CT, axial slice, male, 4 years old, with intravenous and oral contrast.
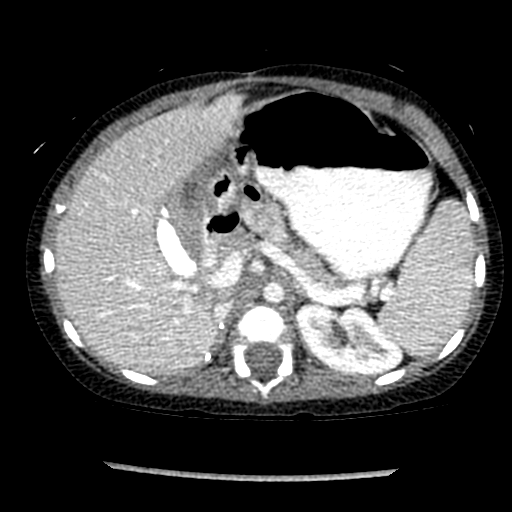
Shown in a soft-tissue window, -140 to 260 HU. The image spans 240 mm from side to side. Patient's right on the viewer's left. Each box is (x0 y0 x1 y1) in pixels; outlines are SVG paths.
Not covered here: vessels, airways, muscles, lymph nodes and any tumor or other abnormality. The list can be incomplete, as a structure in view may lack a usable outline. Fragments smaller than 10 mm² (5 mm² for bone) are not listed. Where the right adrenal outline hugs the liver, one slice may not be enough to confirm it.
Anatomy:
| Organ or tissue | Where |
|---|---|
| Liver | outline M226 94L243 96L231 135L163 191L153 217L161 258L174 278L197 286V291L191 295L212 318L213 339L198 362L177 370L143 369L113 363L81 336L62 300L57 273L62 220L86 170L122 136L150 119L194 104L206 106Z |
| Small intestine | outline M205 163L210 171L203 180L200 196L206 208L198 250L202 274L195 279H186L177 276L162 257L156 216L163 195L184 176Z; outline M247 182L255 183L268 198L274 200L279 206L287 234L285 240L266 239L254 232L245 223L240 212L239 199L243 187Z |
| Duodenum | outline M235 210L239 212V224L233 231L228 233L220 240L217 247L216 259L214 264L211 267H206L203 265L201 258L206 223L210 218L216 214L225 215Z |
| Stomach | outline M296 88L338 94L380 110L412 130L433 153L425 215L397 263L387 271L358 278L336 274L323 255L289 227L283 205L252 179L243 182L230 211H214L206 202L204 184L233 150L241 108Z |
| Pancreas | outline M240 229L245 230L248 233L249 241L236 247L222 262H220L219 249L222 242L228 236Z; outline M294 240H297L313 251L340 281L341 285L338 287H332L320 281L289 253L275 243Z |
| Spinal canal | outline M259 346H266L274 349L278 352L280 357L276 369L268 375H262L254 371L247 360V354L252 349Z |
| Left kidney | outline M310 305L340 312L351 308L364 311L399 347L400 360L389 369L371 373H351L327 366L307 347L300 332L297 311Z |
| Spleen | outline M448 198H456L464 205L469 221L473 258L470 294L457 330L429 355L413 357L384 329L379 314L396 291L399 274L411 248L433 217L439 202Z |
| Bones | (44 249 54 272); (57 206 63 211); (64 320 82 345); (122 369 156 384); (233 344 250 377); outline M256 306L271 308L277 312L282 319L285 328L275 341H249L245 335L240 334V331L238 329L239 322L248 311Z; outline M280 344L291 345L290 353L292 360V370L288 375L284 376L280 381L272 386L264 395L258 387L252 383V381L254 380L265 386L278 376L277 370L283 360V350L279 346Z; (376 370 404 385); (439 329 463 358); (466 192 479 221); (473 255 484 286) |
| Skin surface | outline M294 62L364 70L393 79L428 101L464 146L491 198L503 248L501 299L491 329L477 355L460 378L441 394L361 417L257 419L189 411L158 412L110 401L91 392L73 377L46 341L28 296L25 266L28 229L35 206L50 177L98 117L157 82L193 72L245 71Z |